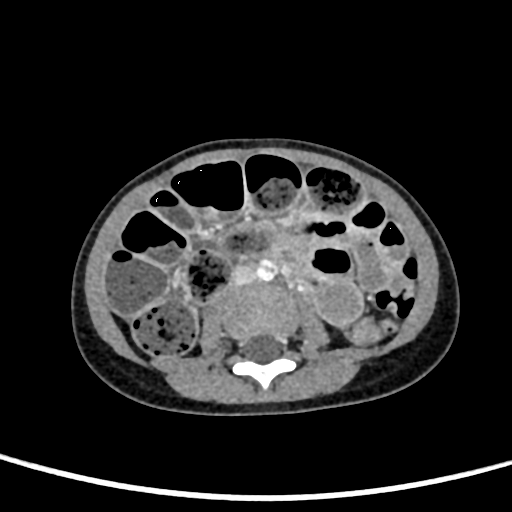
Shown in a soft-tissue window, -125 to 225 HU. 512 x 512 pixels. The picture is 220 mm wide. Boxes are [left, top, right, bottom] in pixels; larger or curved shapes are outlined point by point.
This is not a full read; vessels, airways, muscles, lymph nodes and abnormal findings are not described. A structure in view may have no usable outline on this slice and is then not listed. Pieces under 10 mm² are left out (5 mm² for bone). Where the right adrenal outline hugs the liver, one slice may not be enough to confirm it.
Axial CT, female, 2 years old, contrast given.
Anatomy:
- Duodenum: [311, 281, 363, 327]
- Small intestine: outline 371,200 386,208 408,239 406,254 382,287 368,290 352,281 332,278 296,284 270,258 281,226 288,227 321,214 349,217
- Large intestine: outline 250,153 284,156 355,176 366,184 367,199 359,209 346,216 310,208 289,209 267,216 244,210 221,225 193,232 188,240 188,255 172,269 170,283 175,298 194,306 199,312 197,338 189,350 179,355 159,357 146,352 132,338 129,320 112,311 102,294 104,271 117,235 139,206 176,172 195,164; outline 256,221 269,221 277,227 277,236 268,252 259,259 250,253 236,257 232,262 232,282 227,292 207,305 199,306 194,303 185,288 185,274 192,253 198,249 213,248 226,231; outline 411,255 417,259 418,280 415,301 410,315 399,324 395,333 370,346 361,346 350,341 345,332 364,318 375,316 378,319 389,319 393,315 392,311 376,306 374,296 387,285 391,274 401,265 404,259
- Bones: outline 278,359 291,360 295,363 295,367 292,370 280,372 275,375 265,388 258,380 251,375 236,374 233,371 234,365 238,362 250,361 259,365 266,365
- Skin surface: outline 235,139 298,140 339,150 378,168 419,203 447,247 459,292 459,315 454,337 443,357 427,374 395,393 358,404 283,415 214,416 165,411 144,405 114,390 94,373 74,336 71,287 78,254 95,219 124,185 152,166 194,146